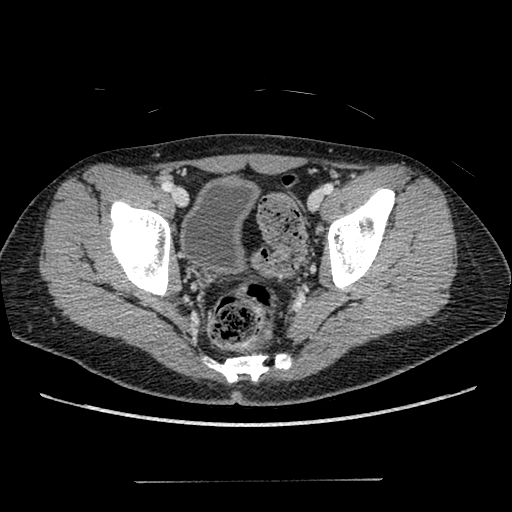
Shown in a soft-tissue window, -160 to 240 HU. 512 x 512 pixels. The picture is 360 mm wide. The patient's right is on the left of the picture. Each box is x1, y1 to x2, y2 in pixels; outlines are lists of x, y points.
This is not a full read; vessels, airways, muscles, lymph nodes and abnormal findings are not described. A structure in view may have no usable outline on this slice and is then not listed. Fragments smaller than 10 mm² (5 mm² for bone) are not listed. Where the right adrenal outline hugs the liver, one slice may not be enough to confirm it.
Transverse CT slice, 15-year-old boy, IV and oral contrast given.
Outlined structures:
| Label | Position |
|---|---|
| Urinary bladder | outline [217, 177, 250, 180, 260, 189, 255, 203, 240, 226, 245, 261, 245, 269, 241, 272, 206, 269, 185, 259, 180, 250, 184, 217, 201, 187] |
| Rectum | outline [252, 280, 268, 284, 276, 293, 276, 303, 265, 339, 256, 347, 243, 352, 215, 347, 207, 333, 208, 319, 215, 302, 222, 294, 245, 281] |
| Large intestine | outline [287, 172, 294, 172, 298, 176, 291, 187, 305, 216, 308, 245, 297, 274, 283, 281, 273, 281, 259, 275, 251, 263, 252, 253, 264, 244, 256, 215, 260, 199, 267, 194, 278, 192, 281, 189, 278, 179] |
| Skeleton | outline [119, 201, 130, 207, 156, 213, 163, 218, 170, 229, 168, 281, 166, 290, 161, 295, 146, 291, 133, 283, 112, 251, 110, 232, 113, 223, 110, 213, 112, 206]; outline [253, 355, 265, 356, 265, 358, 261, 362, 261, 365, 263, 367, 266, 367, 267, 370, 262, 372, 255, 380, 253, 380, 248, 373, 238, 373, 236, 375, 237, 379, 231, 382, 220, 371, 206, 365, 202, 359, 206, 356, 212, 360, 211, 363, 213, 365, 214, 363, 223, 365, 228, 359]; x1=276 y1=354 x2=290 y2=369; outline [382, 188, 391, 190, 394, 200, 377, 253, 362, 276, 343, 288, 338, 287, 331, 274, 329, 229, 336, 220, 354, 212] |
| Outer skin contour | outline [211, 134, 275, 134, 310, 138, 397, 152, 422, 163, 444, 180, 475, 213, 510, 264, 510, 295, 501, 320, 488, 331, 373, 387, 306, 405, 277, 409, 200, 407, 147, 397, 18, 339, 1, 295, 0, 248, 29, 203, 68, 168, 94, 154] |